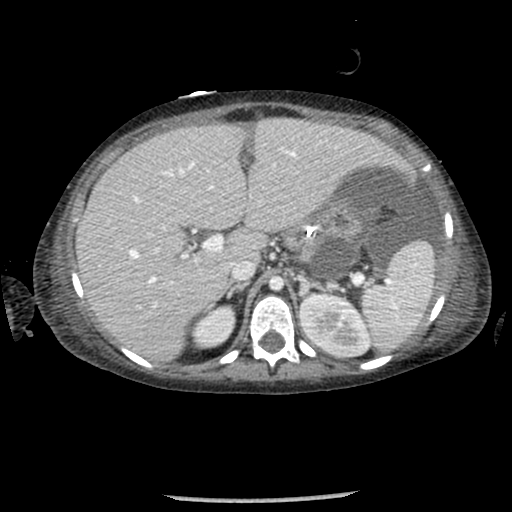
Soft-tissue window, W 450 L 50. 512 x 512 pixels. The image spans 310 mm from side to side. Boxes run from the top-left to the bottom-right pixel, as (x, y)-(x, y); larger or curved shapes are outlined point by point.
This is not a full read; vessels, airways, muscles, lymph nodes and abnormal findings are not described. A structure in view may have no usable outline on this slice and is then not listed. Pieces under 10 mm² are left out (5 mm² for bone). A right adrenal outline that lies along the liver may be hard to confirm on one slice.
Pediatric CT, axial slice, 8 y, girl, with intravenous contrast.
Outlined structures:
[{"structure": "vertebral canal", "location": ["(258, 331)-(285, 353)"]},
{"structure": "liver", "location": ["outline (274, 117) (291, 117) (366, 132) (392, 146) (414, 171) (409, 173) (396, 163) (374, 163) (354, 169) (342, 177) (316, 208) (284, 227) (254, 227) (241, 219) (224, 229) (181, 222) (181, 228) (191, 240) (185, 253) (188, 256) (204, 250) (211, 254) (226, 253) (235, 244) (231, 237) (237, 230) (262, 234) (265, 241) (255, 258) (237, 261) (229, 270) (220, 292) (192, 314) (175, 354) (164, 360) (155, 360) (133, 351) (115, 337) (96, 314) (80, 279) (76, 229) (97, 181) (114, 161) (140, 142) (177, 128) (204, 124) (246, 125) (237, 158) (247, 180) (255, 154) (256, 123)"]},
{"structure": "spleen", "location": ["outline (418, 240) (427, 241) (434, 256) (434, 279) (429, 301) (418, 324) (405, 340) (392, 349) (377, 351) (363, 312) (362, 297) (371, 287) (390, 284) (387, 274) (390, 260) (401, 248)"]},
{"structure": "stomach", "location": ["outline (332, 202) (342, 202) (356, 208) (364, 228) (358, 233) (336, 234) (324, 238) (309, 258) (305, 260) (285, 245) (282, 234) (326, 204)"]},
{"structure": "right adrenal", "location": ["(226, 280)-(249, 299)"]},
{"structure": "left adrenal", "location": ["outline (298, 274) (301, 274) (313, 281) (319, 282) (326, 291) (310, 287) (306, 293) (297, 299) (301, 283) (299, 278) (296, 276)"]},
{"structure": "right kidney", "location": ["(194, 306)-(234, 346)"]},
{"structure": "left kidney", "location": ["outline (311, 294) (336, 295) (349, 301) (369, 334) (370, 346) (364, 353) (337, 357) (307, 337) (300, 322) (299, 310) (302, 301)"]},
{"structure": "bone", "location": ["(72, 273)-(83, 296)", "(122, 348)-(151, 367)", "(220, 350)-(237, 363)", "outline (271, 296) (279, 298) (289, 309) (291, 322) (293, 324) (293, 347) (298, 355) (297, 361) (290, 361) (285, 357) (281, 357) (277, 359) (273, 365) (270, 365) (266, 359) (262, 357) (256, 358) (254, 356) (254, 346) (250, 330) (252, 315) (258, 303) with a hole (270, 327) (278, 331) (285, 340) (285, 345) (278, 352) (273, 354) (267, 352) (257, 344) (260, 337)", "(300, 341)-(315, 356)", "(361, 356)-(390, 369)", "(429, 296)-(444, 320)", "(445, 213)-(452, 237)"]},
{"structure": "body surface (skin)", "location": ["outline (237, 90) (299, 90) (365, 102) (401, 121) (435, 155) (463, 200) (485, 250) (491, 274) (490, 320) (468, 344) (441, 359) (354, 387) (284, 395) (196, 393) (146, 385) (92, 365) (64, 347) (41, 321) (36, 321) (22, 333) (13, 329) (1, 298) (1, 280) (26, 280) (30, 276) (36, 248) (48, 219) (67, 185) (94, 150) (123, 124) (150, 108) (193, 92)"]}]